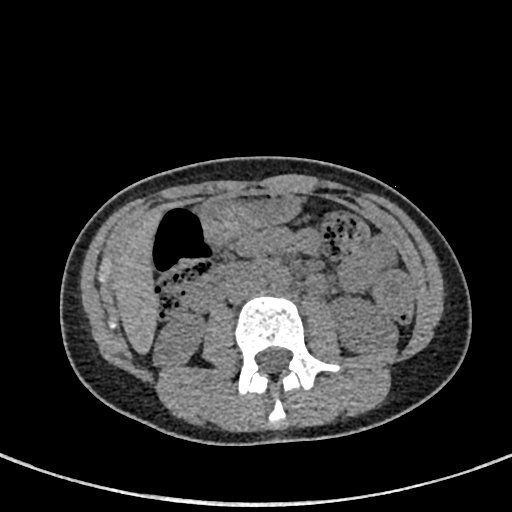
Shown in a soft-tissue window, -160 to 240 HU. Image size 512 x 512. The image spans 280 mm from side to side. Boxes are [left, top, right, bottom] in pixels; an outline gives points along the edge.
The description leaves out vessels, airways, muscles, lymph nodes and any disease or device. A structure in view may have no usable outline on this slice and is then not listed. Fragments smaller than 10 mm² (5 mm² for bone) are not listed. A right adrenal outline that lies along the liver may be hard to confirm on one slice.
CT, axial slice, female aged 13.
Outlined structures:
- Liver: outline 165,203 167,205 153,228 148,250 156,324 148,351 141,354 130,341 122,321 115,294 116,273 124,240 133,224 152,208
- Large intestine: outline 173,207 186,207 198,216 207,241 218,253 218,262 190,287 190,308 159,322 151,248 158,220 166,210; [320, 208, 373, 266]; outline 412,300 414,301 414,310 411,322 408,325 405,325 394,319 391,315 392,313 403,309
- Right kidney: [153, 314, 206, 366]
- Duodenum: outline 264,258 278,258 283,260 285,264 243,283 211,309 198,311 192,306 189,293 207,274 227,264
- Stomach: outline 258,189 282,190 297,196 300,199 300,206 295,216 283,223 245,230 225,245 211,243 203,218 196,206 218,194
- Small intestine: outline 306,224 318,228 319,252 336,268 354,264 379,234 387,236 396,250 396,262 413,280 414,290 410,298 401,307 390,310 363,293 311,297 303,291 283,255 242,256 232,246 246,232 275,227 298,231
- Left kidney: outline 343,297 365,299 378,306 389,316 398,331 397,342 393,349 377,353 355,353 342,345 328,311 328,304
- Skeleton: outline 258,297 283,298 291,302 301,322 307,352 320,362 339,368 335,371 319,370 308,389 300,384 286,390 283,380 292,371 289,363 293,352 286,347 272,344 254,355 257,373 267,380 265,389 259,393 241,393 239,381 244,359 236,339 236,329 243,307; [269, 400, 285, 421]
- Outer skin contour: outline 240,156 308,158 363,172 406,197 440,231 465,278 471,304 471,333 461,364 434,395 395,419 349,435 311,441 228,446 198,443 158,431 107,406 84,386 64,348 60,326 60,289 68,255 85,224 112,196 143,178 188,164